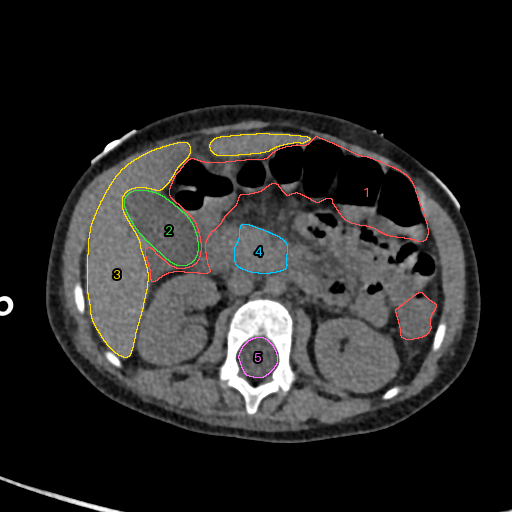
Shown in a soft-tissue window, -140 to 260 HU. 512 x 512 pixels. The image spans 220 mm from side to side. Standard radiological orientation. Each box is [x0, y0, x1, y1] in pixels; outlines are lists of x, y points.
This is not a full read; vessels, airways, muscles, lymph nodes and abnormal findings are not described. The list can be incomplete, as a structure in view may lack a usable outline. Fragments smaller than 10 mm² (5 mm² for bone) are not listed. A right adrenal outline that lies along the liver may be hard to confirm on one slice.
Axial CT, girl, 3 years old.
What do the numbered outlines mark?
1: large intestine
2: gallbladder
3: liver
4: pancreas
5: spinal canal
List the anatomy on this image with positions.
Liver: outline 177,142 187,142 190,153 169,182 160,190 132,188 122,197 123,211 139,239 148,272 133,347 130,355 123,357 106,344 91,318 87,293 90,226 106,190 122,168 151,150; [209, 133, 310, 155]
Gallbladder: outline 133,190 156,192 187,215 194,226 198,241 197,255 191,263 176,265 170,262 138,232 124,207 125,196
Right kidney: outline 192,274 205,276 216,287 213,298 205,307 193,305 181,314 181,319 187,325 201,325 205,328 205,345 194,356 180,363 160,365 144,360 138,352 137,339 154,296 167,281
Large intestine: outline 315,136 406,174 415,187 425,216 426,239 417,241 390,236 372,227 351,223 341,216 330,198 315,202 296,192 286,195 272,183 261,191 241,194 236,205 208,236 205,251 209,272 174,271 151,281 145,248 152,248 177,268 191,266 200,255 201,243 195,222 169,195 175,174 188,159 205,162 263,159 282,147 305,145; [395, 292, 436, 339]
Duodenum: [208, 225, 237, 270]; [288, 270, 317, 293]
Pancreas: [234, 224, 287, 273]
Spinal canal: [238, 337, 277, 377]
Small intestine: outline 296,205 334,210 348,224 425,245 438,263 434,282 395,306 393,317 384,328 322,303 317,296 318,279 309,272 290,267 288,263 290,247 281,226 286,214
Left kidney: outline 344,317 362,322 389,338 397,353 397,374 373,391 358,393 339,387 328,381 318,367 315,356 318,327 327,320
Bones: [75, 286, 83, 310]; [106, 352, 119, 365]; outline 256,300 278,303 287,311 291,319 288,365 292,379 286,390 279,386 276,391 262,397 255,411 249,413 244,395 229,385 227,379 222,379 221,372 227,359 228,335 234,316 242,306 with a hole 252,335 269,337 279,354 279,363 272,375 273,380 257,388 252,388 236,375 238,367 235,354 240,345; [385, 389, 396, 397]; [434, 325, 444, 348]
Skin surface: outline 226,104 257,104 316,112 368,128 428,169 455,198 477,263 480,286 477,334 471,354 454,381 407,418 368,433 293,443 194,432 114,401 83,376 60,346 46,308 47,267 58,217 80,176 106,146 128,132 179,112